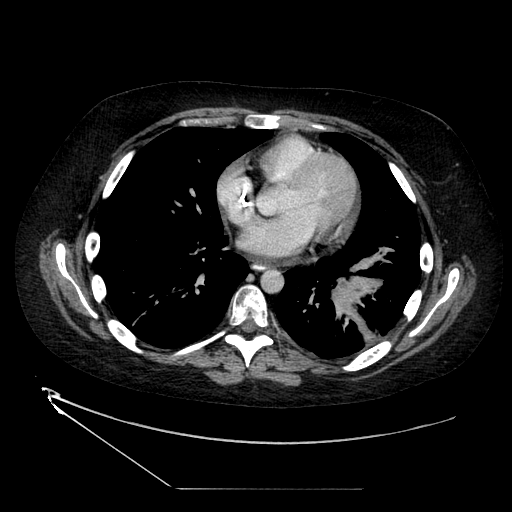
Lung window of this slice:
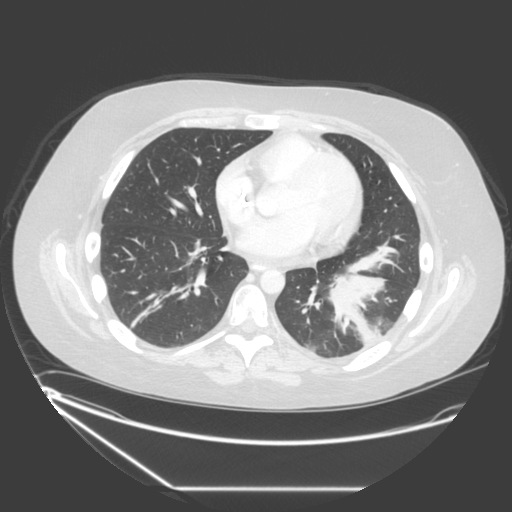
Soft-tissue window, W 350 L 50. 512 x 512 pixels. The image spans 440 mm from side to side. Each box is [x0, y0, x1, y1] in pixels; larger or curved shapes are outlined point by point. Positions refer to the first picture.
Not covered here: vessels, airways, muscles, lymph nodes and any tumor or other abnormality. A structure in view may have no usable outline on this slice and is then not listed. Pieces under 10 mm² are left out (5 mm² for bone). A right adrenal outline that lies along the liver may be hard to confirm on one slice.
Pediatric CT, axial slice, male aged 16, IV and oral contrast given.
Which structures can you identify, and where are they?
Spinal canal: outline 247,319 252,320 256,324 256,327 251,331 246,331 242,328 242,323
Right lung: outline 174,128 240,128 269,130 271,134 228,163 215,181 215,201 223,235 227,239 221,249 243,258 249,269 247,274 234,289 223,316 212,329 184,345 159,347 141,339 114,312 100,272 100,229 104,206 134,157 147,144 with a hole 192,186 196,192 195,198 187,191 with a hole 173,199 184,206 178,208 173,204 with a hole 197,202 202,209 200,215 195,210 with a hole 198,240 206,248 192,258 189,253 with a hole 202,270 206,274 206,284 200,287 197,296 191,284 with a hole 174,286 184,289 171,294 170,291 with a hole 184,291 187,291 188,294 184,298 180,298 179,296 with a hole 156,298 160,301 159,308 153,305 with a hole 145,309 149,313 132,327 131,323
Left lung: outline 326,132 352,136 376,152 413,206 419,225 419,280 400,315 384,333 377,325 370,324 362,312 366,308 366,300 377,301 375,294 383,289 384,279 370,277 363,272 383,264 395,265 388,257 396,250 387,241 349,265 329,285 328,299 334,313 332,319 344,333 350,325 354,326 362,344 360,349 340,357 323,357 313,347 301,345 283,327 274,308 289,270 314,268 319,260 341,252 360,223 362,186 358,174 347,158 322,138 with a hole 314,285 314,300 320,303 317,309 306,305 310,288
Heart: outline 286,130 323,142 342,155 351,166 357,183 355,209 337,241 316,255 290,261 248,258 234,247 228,237 218,201 218,179 233,162
Esophagus: [251, 263, 268, 270]
Bones: outline 59,243 62,244 66,250 66,271 78,286 87,304 97,315 97,317 92,316 88,312 80,301 74,285 67,278 64,277 58,269 55,259 55,249; outline 91,233 95,233 98,235 99,248 97,253 90,261 86,256 85,242 86,238; outline 96,275 101,278 105,286 105,294 99,301 97,301 94,297 91,285 92,278; outline 130,152 132,152 132,155 127,166 111,192 104,197 103,192 108,178 120,160; outline 111,320 115,320 122,324 134,336 134,345 141,351 140,352 128,348 113,335 108,327 108,323; outline 220,332 224,333 199,348 183,354 178,353 180,350 207,340; [180, 120, 191, 125]; outline 230,334 238,335 246,341 250,341 260,335 266,335 273,342 270,345 264,345 259,348 252,355 249,361 249,365 247,366 245,364 244,357 239,349 225,340 225,337; outline 249,285 255,286 261,292 265,301 267,313 265,318 267,323 262,327 258,325 254,318 251,316 247,316 236,325 233,324 235,318 232,317 232,299 242,286; outline 250,114 279,116 279,119 277,120 278,126 275,128 263,128 251,127 249,125 246,125 246,118; [312, 124, 324, 129]; outline 384,341 388,342 390,347 388,351 378,360 356,370 344,369 345,366 349,365 362,352; outline 391,163 396,166 403,174 415,196 415,201 409,198 394,176 390,168; outline 417,290 421,292 420,303 414,316 409,320 404,313 404,308 410,297; outline 454,268 456,268 459,272 459,278 454,290 450,296 434,310 425,325 416,334 410,336 410,332 414,330 423,321 436,302 445,294 448,275; outline 426,243 430,246 433,254 433,264 428,272 422,269 420,265 420,250
Skin surface: outline 180,80 355,90 399,100 444,121 459,137 479,172 503,241 499,305 489,329 474,351 452,371 386,397 291,409 206,403 127,389 85,373 55,355 31,329 16,290 14,243 26,203 59,146 93,106 126,90